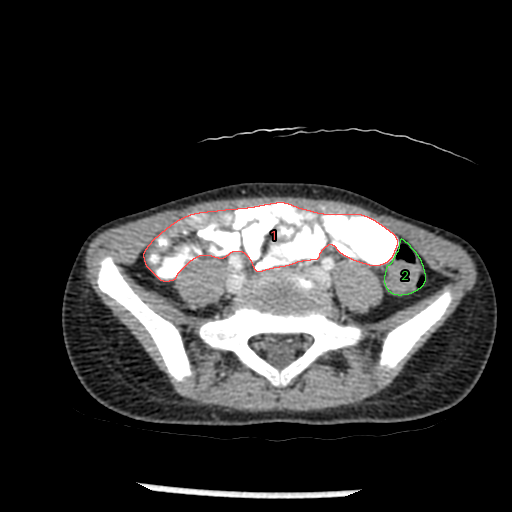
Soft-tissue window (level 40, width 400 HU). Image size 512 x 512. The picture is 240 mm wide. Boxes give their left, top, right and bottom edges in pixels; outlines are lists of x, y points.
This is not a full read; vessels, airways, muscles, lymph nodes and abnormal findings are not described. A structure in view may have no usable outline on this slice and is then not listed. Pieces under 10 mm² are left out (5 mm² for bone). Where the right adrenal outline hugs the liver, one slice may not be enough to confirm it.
CT, axial slice, female aged 7, with intravenous and oral contrast.
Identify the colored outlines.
1: small bowel
2: large bowel
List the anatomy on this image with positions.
[{"structure": "small bowel", "location": ["outline (276, 202) (324, 214) (367, 216) (395, 235) (397, 245) (394, 253) (383, 264) (369, 265) (343, 255) (329, 244) (317, 259) (262, 271) (256, 271) (241, 251) (233, 251) (223, 258) (200, 255) (169, 281) (160, 280) (145, 264) (143, 253) (151, 241) (185, 216)"]},
{"structure": "large bowel", "location": ["left=384, top=238, right=425, bottom=295"]},
{"structure": "bone", "location": ["outline (108, 257) (111, 258) (132, 291) (153, 312) (169, 322) (178, 331) (188, 361) (189, 375) (185, 375) (180, 380) (176, 379) (169, 372) (145, 326) (128, 309) (100, 289) (98, 279) (102, 266) (101, 262)", "outline (243, 308) (285, 317) (320, 314) (338, 326) (357, 328) (359, 336) (351, 344) (323, 351) (285, 384) (275, 385) (247, 365) (234, 351) (212, 346) (200, 335) (203, 325) (227, 319) with a hole (301, 331) (311, 334) (314, 343) (280, 373) (259, 358) (247, 345) (248, 338) (260, 332)", "outline (446, 292) (449, 293) (450, 301) (440, 318) (419, 337) (407, 353) (393, 367) (389, 367) (386, 364) (382, 365) (380, 363) (381, 354) (388, 334) (424, 310)"]},
{"structure": "body surface (skin)", "location": ["outline (250, 182) (313, 183) (341, 188) (442, 228) (468, 243) (485, 265) (496, 301) (496, 328) (491, 351) (468, 394) (438, 414) (406, 423) (267, 423) (227, 427) (139, 421) (120, 415) (94, 399) (72, 367) (62, 329) (66, 283) (85, 241) (99, 227) (117, 218) (206, 190)"]}]